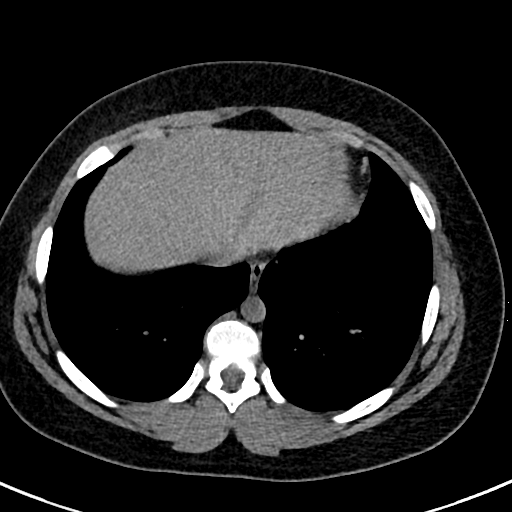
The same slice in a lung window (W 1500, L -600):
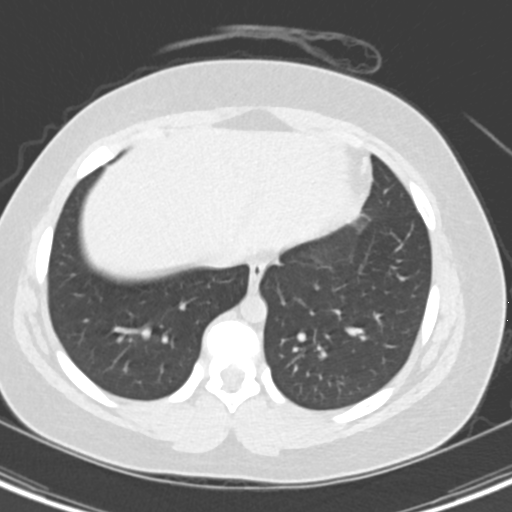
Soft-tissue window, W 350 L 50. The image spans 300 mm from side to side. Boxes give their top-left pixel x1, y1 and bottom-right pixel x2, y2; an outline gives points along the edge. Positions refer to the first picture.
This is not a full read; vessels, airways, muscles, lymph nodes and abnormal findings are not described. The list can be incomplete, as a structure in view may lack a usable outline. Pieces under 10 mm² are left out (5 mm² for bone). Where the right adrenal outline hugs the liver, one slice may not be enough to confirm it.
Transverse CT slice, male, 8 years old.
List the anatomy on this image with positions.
| Organ or tissue | Where |
|---|---|
| Vertebral canal | outline [228, 368, 235, 368, 243, 373, 243, 380, 240, 385, 236, 388, 227, 387, 222, 380, 221, 372] |
| Right lung | outline [105, 165, 108, 165, 91, 188, 81, 215, 83, 247, 96, 268, 112, 276, 148, 278, 193, 266, 227, 268, 246, 264, 249, 267, 247, 294, 238, 305, 217, 316, 205, 328, 201, 352, 185, 382, 170, 395, 151, 401, 127, 399, 101, 389, 68, 356, 48, 314, 46, 275, 56, 221, 76, 183] |
| Left lung | outline [371, 155, 382, 160, 401, 181, 429, 233, 431, 286, 421, 326, 405, 364, 384, 387, 346, 407, 324, 411, 307, 409, 293, 403, 278, 390, 264, 360, 262, 339, 266, 304, 258, 292, 258, 285, 266, 267, 280, 263, 278, 257, 282, 251, 324, 238, 360, 215, 372, 181] with a hole [349, 327, 358, 327, 362, 332, 353, 336, 347, 332] |
| Heart | outline [348, 184, 351, 186, 357, 196, 357, 207, 350, 216, 334, 225, 342, 194] |
| Esophagus | x1=252 y1=260 x2=263 y2=280 |
| Liver | outline [208, 129, 313, 134, 337, 142, 345, 154, 346, 176, 327, 225, 307, 239, 226, 259, 197, 259, 135, 272, 115, 271, 97, 263, 86, 245, 84, 215, 90, 196, 108, 168, 160, 136] |
| Bone | outline [48, 228, 51, 228, 51, 244, 45, 274, 42, 280, 40, 281, 36, 273, 36, 255, 41, 237]; outline [59, 352, 62, 353, 114, 405, 106, 405, 94, 399, 80, 389, 63, 370, 57, 355]; outline [102, 146, 108, 149, 112, 154, 112, 157, 84, 175, 78, 177, 77, 172, 82, 162, 92, 152]; outline [197, 364, 201, 366, 203, 370, 203, 375, 191, 394, 181, 401, 171, 401, 170, 397, 188, 381]; outline [226, 321, 236, 321, 251, 329, 258, 343, 257, 352, 248, 359, 255, 370, 253, 378, 258, 384, 259, 390, 247, 397, 232, 412, 206, 387, 210, 379, 210, 364, 215, 357, 208, 348, 207, 337, 214, 326] with a hole [232, 362, 245, 372, 245, 377, 238, 391, 226, 393, 220, 389, 222, 381, 219, 373]; outline [267, 368, 273, 386, 283, 399, 283, 401, 281, 402, 277, 402, 271, 397, 262, 380, 262, 374]; outline [386, 389, 391, 389, 391, 393, 388, 398, 380, 406, 369, 413, 345, 422, 338, 422, 334, 419, 336, 416, 346, 412, 364, 400]; outline [412, 183, 421, 190, 429, 202, 435, 221, 433, 228, 430, 228, 427, 225, 422, 214, 418, 209, 410, 186]; outline [434, 286, 436, 287, 439, 295, 438, 309, 431, 333, 424, 342, 422, 333, 423, 322, 430, 292] |
| Body surface (skin) | outline [218, 60, 294, 63, 328, 70, 375, 86, 417, 112, 438, 133, 461, 169, 497, 249, 505, 290, 505, 311, 497, 354, 477, 404, 467, 419, 432, 449, 385, 467, 315, 481, 262, 481, 142, 471, 114, 465, 52, 441, 27, 425, 1, 397, 1, 211, 46, 147, 89, 105, 157, 72] |